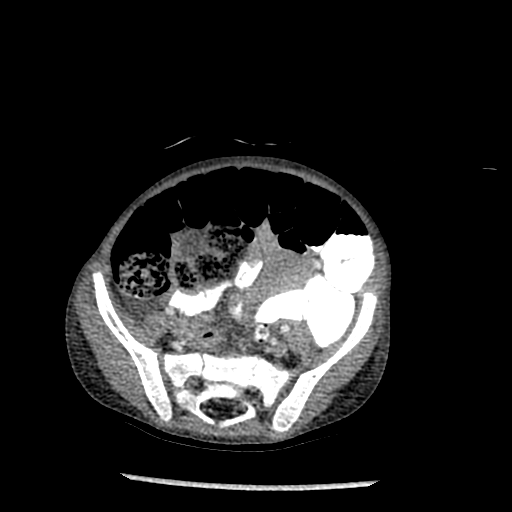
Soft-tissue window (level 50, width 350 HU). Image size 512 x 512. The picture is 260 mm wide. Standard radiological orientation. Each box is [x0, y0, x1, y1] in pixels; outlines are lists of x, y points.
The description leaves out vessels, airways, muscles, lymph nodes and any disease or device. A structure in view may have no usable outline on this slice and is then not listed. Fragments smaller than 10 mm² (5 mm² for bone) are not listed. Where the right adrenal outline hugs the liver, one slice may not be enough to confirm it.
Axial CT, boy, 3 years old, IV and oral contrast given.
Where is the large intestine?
Outline 226,165 282,170 325,188 355,208 368,233 334,233 321,245 309,245 299,253 280,245 268,220 264,219 255,228 254,237 234,268 219,283 186,289 175,285 151,298 138,298 119,290 111,278 108,253 129,214 156,192 193,174; outline 176,324 202,324 210,326 221,335 221,344 216,349 196,349 183,351 169,349 163,345 162,338 165,331 169,327; outline 263,323 287,325 290,327 290,331 287,336 280,341 266,347 257,348 252,343 251,330 255,326.
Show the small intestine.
Outline 264,224 276,243 293,253 322,246 335,234 370,238 373,267 353,294 353,315 349,325 331,343 319,346 309,326 301,319 239,323 228,314 223,298 212,308 196,315 178,315 170,310 169,301 174,292 206,288 223,280 244,258.
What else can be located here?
Bones: outline 95,273 101,274 113,310 128,333 138,343 156,354 157,366 170,406 170,417 167,420 160,417 147,396 132,356 109,328 99,312 93,275; outline 167,354 198,354 202,359 204,354 223,359 256,357 279,371 287,372 288,376 270,404 265,403 261,389 255,385 243,386 224,379 207,379 201,373 187,376 182,388 185,391 191,391 195,396 216,385 225,385 235,391 233,396 210,396 199,403 199,411 213,422 209,423 189,409 181,407 176,400 182,387 175,385 169,372 166,371 164,357; outline 249,406 253,408 254,414 252,417 228,425 221,424 227,420 237,418 240,416 242,417 247,412; outline 367,292 375,296 376,301 366,332 315,383 298,416 290,423 288,428 282,431 275,429 273,422 276,411 290,394 299,377 325,363 347,340 356,325 364,295
Skin surface: outline 250,157 277,158 318,173 337,187 380,233 391,267 389,349 374,391 358,409 343,419 278,443 221,445 164,433 97,402 73,371 66,346 65,317 72,286 83,265 156,187 198,164